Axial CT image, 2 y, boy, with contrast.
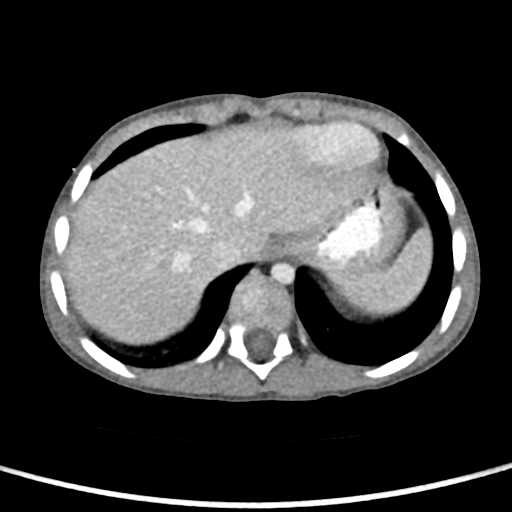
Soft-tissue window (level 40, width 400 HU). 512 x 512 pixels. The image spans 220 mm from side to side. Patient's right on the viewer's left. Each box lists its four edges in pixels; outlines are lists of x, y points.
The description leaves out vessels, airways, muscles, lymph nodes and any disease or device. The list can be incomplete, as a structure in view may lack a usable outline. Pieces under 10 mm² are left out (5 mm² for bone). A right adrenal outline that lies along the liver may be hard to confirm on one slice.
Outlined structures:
| Organ or tissue | Where |
|---|---|
| Spinal canal | outline (257, 326) (262, 326) (269, 329) (275, 338) (273, 347) (269, 352) (264, 355) (256, 355) (251, 352) (245, 342) (248, 332) (252, 328) |
| Right lung | outline (188, 124) (198, 126) (200, 129) (194, 133) (165, 139) (163, 141) (150, 145) (126, 157) (103, 172) (99, 174) (98, 173) (99, 168) (119, 147) (136, 136) (153, 128); left=121, top=357, right=143, bottom=363; outline (236, 276) (238, 279) (231, 290) (225, 311) (206, 346) (194, 355) (185, 356) (180, 354) (176, 357) (167, 357) (188, 343) (192, 334) (198, 328) (203, 319) (203, 314) (206, 310) (206, 303) (212, 292) (222, 282) |
| Left lung | outline (387, 138) (401, 145) (418, 162) (435, 188) (451, 238) (451, 279) (441, 314) (416, 345) (381, 363) (353, 363) (329, 355) (315, 343) (296, 307) (296, 278) (299, 274) (305, 275) (333, 312) (342, 321) (359, 329) (374, 330) (391, 324) (404, 316) (420, 298) (434, 268) (434, 230) (416, 193) (398, 181) (392, 172) |
| Heart | outline (339, 121) (353, 122) (365, 127) (373, 134) (379, 146) (379, 155) (374, 161) (356, 168) (333, 168) (317, 165) (306, 160) (300, 154) (288, 135) (288, 132) (294, 128) (319, 126) |
| Liver | outline (267, 118) (284, 120) (292, 125) (285, 134) (297, 154) (308, 164) (325, 170) (374, 169) (379, 180) (372, 188) (344, 202) (308, 229) (271, 231) (258, 259) (243, 259) (240, 248) (228, 239) (214, 241) (208, 251) (215, 275) (203, 284) (197, 308) (191, 317) (165, 337) (143, 344) (128, 343) (87, 321) (70, 296) (65, 276) (65, 255) (74, 235) (74, 218) (90, 188) (112, 170) (152, 148) |
| Spleen | outline (421, 227) (430, 231) (431, 260) (423, 284) (405, 306) (389, 313) (364, 316) (346, 314) (333, 303) (324, 290) (328, 272) (356, 277) (383, 272) (395, 262) (411, 236) |
| Stomach | outline (383, 174) (387, 175) (387, 181) (405, 211) (403, 240) (387, 268) (355, 275) (324, 269) (273, 249) (275, 237) (315, 228) (347, 202) (374, 189) |
| Bones | left=51, top=272, right=66, bottom=313; left=55, top=217, right=68, bottom=252; left=72, top=165, right=91, bottom=200; outline (83, 339) (88, 340) (103, 352) (122, 364) (132, 376) (124, 376) (102, 365) (92, 357) (84, 348) (82, 344); left=198, top=329, right=223, bottom=362; outline (236, 325) (240, 325) (244, 329) (242, 333) (242, 341) (247, 353) (245, 358) (253, 364) (263, 365) (272, 361) (276, 357) (274, 354) (274, 349) (278, 338) (281, 334) (284, 334) (287, 337) (291, 351) (288, 354) (282, 356) (279, 361) (268, 371) (266, 375) (263, 378) (261, 378) (240, 358) (232, 355) (229, 352) (232, 343) (230, 330) (233, 326); left=366, top=352, right=417, bottom=377; left=436, top=174, right=454, bottom=214; left=441, top=287, right=460, bottom=331; left=454, top=230, right=465, bottom=269 |
| Skin surface | outline (300, 91) (350, 96) (390, 110) (418, 135) (451, 179) (473, 229) (480, 274) (475, 314) (460, 342) (432, 366) (395, 383) (346, 395) (299, 401) (218, 401) (147, 393) (107, 379) (70, 357) (53, 337) (44, 317) (39, 289) (40, 257) (55, 200) (68, 177) (95, 143) (126, 118) (175, 100) (218, 93) (263, 96) |